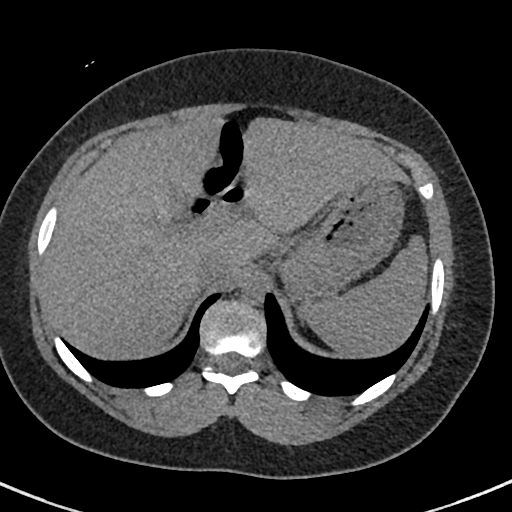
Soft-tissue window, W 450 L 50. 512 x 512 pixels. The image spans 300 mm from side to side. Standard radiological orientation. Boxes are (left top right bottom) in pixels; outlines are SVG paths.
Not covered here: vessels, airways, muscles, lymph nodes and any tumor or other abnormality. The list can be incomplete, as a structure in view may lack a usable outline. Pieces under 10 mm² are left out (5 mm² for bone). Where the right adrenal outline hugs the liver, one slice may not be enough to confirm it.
Transverse CT slice, boy, 8 years old.
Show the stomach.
Outline M377 178L394 181L403 197L404 214L397 238L383 259L351 283L339 288L329 259L304 238L325 220L339 201Z.
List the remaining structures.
Vertebral canal: outline M226 352H236L242 355L249 361V366L235 375H229L217 370L214 364L215 361L218 357Z
Right lung: outline M212 295L217 297L201 315L197 328L199 342L189 364L176 377L168 381L146 387L111 385L93 375L70 349L74 348L90 358L103 362H131L161 356L173 350L186 337L200 305Z
Left lung: outline M269 294L275 299L285 329L295 344L314 356L330 360H371L387 356L406 343L423 317L424 323L415 346L398 369L358 393L323 395L293 383L274 362L268 348V324L264 306Z
Liver: outline M206 118H221V123L213 154L201 173L196 190L183 207L188 218L222 222L241 207L247 191L245 133L250 123L258 118L310 124L360 139L391 159L410 183L394 177L377 176L345 194L335 195L305 224L285 233L272 248L207 286L160 350L123 359L99 357L81 350L51 325L38 292V267L58 227L62 202L84 173L123 135Z
Spleen: outline M415 234L420 235L425 243L427 277L421 310L410 333L397 347L379 355L355 357L334 350L307 323L300 305L310 300L334 298L373 279L390 265Z
Pancreas: outline M297 244H304L314 249L328 263L336 282V291L333 294L303 300L295 299L288 294L280 278L279 266Z
Duodenum: outline M242 179L244 180L243 196L237 208L230 215L223 219L219 220L212 217L208 210L210 205L232 184Z
Large bowel: outline M228 118H236L239 123L243 143V167L240 173L210 201L200 215H189L186 212V206L200 189L202 176L214 160L222 126Z
Bone: outline M52 209L55 210L56 216L54 227L47 245L40 253L38 250L39 230L46 215Z; outline M56 338H58L63 343L87 372L90 377L89 381L85 380L72 371L61 358L56 347Z; (145 383 172 396); outline M204 371L222 373L231 377L247 373L249 371H253L257 374L258 377L253 381L241 384L233 393H230L222 384L212 382L206 379L203 375Z; outline M250 333L254 335L255 339L251 340L249 345L252 348H254L258 344L260 346L259 351L252 356L244 355L235 350H230L216 354L207 349L214 348L218 343L217 341L226 336H240L244 334L247 336Z; outline M285 381L307 392L309 395L304 400L292 399L283 390L282 382Z; outline M392 375L394 376L393 381L389 387L382 393L369 401L358 404L353 403L370 387Z; (419 184 432 198); outline M437 260L441 262L444 275L441 301L436 311H434L432 307L431 284L434 264Z
Body surface (skin): outline M228 48H271L313 54L363 70L401 88L439 123L481 206L491 247L495 284L491 330L483 355L441 422L409 450L372 467L321 477L269 479L225 471L164 469L110 459L78 447L50 430L26 406L1 369L0 213L22 172L65 122L111 85L173 58Z